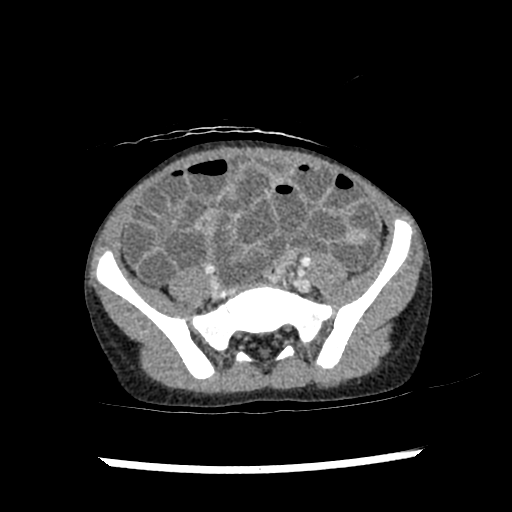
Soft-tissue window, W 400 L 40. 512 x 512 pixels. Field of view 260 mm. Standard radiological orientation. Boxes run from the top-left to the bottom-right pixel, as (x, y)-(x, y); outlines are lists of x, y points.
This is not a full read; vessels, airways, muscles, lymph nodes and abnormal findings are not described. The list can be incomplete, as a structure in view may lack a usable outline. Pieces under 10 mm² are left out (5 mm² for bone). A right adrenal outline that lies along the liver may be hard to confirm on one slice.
CT, axial slice, female aged 5, contrast-enhanced.
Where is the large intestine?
Outline (289, 250) (293, 250) (297, 257) (291, 266) (285, 281) (279, 284) (268, 282) (264, 278) (265, 273); 1.6 cm².
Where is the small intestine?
Outline (236, 155) (303, 160) (352, 177) (371, 202) (381, 225) (381, 249) (373, 265) (360, 272) (351, 272) (341, 260) (325, 251) (313, 249) (299, 253) (291, 247) (267, 267) (259, 283) (246, 287) (230, 288) (222, 284) (212, 263) (182, 268) (163, 287) (152, 287) (142, 281) (132, 271) (122, 252) (124, 228) (135, 204) (171, 170) (201, 160); 65.9 cm².
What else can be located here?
Bones: outline (107, 251) (111, 252) (117, 267) (129, 285) (149, 306) (169, 317) (185, 320) (191, 340) (213, 368) (214, 371) (209, 377) (202, 379) (195, 377) (189, 371) (169, 338) (143, 312) (97, 278) (96, 270) (99, 259); outline (259, 287) (277, 288) (329, 306) (332, 313) (321, 322) (316, 334) (309, 341) (302, 340) (294, 325) (285, 323) (271, 331) (236, 330) (229, 337) (226, 347) (221, 350) (213, 347) (194, 326) (192, 320) (195, 316) (216, 310) (240, 293); (236, 352)-(249, 361); (277, 346)-(293, 359); outline (396, 220) (404, 221) (411, 228) (406, 257) (363, 312) (354, 326) (339, 360) (332, 367) (324, 368) (317, 363) (317, 360) (333, 329) (336, 314) (341, 307) (361, 297) (379, 275) (392, 245)
Skin surface: outline (228, 136) (264, 138) (321, 152) (379, 187) (413, 217) (429, 255) (432, 300) (419, 361) (401, 386) (379, 395) (342, 401) (266, 402) (197, 408) (145, 403) (131, 396) (120, 384) (98, 343) (86, 305) (84, 274) (94, 236) (121, 196) (158, 164) (189, 145)